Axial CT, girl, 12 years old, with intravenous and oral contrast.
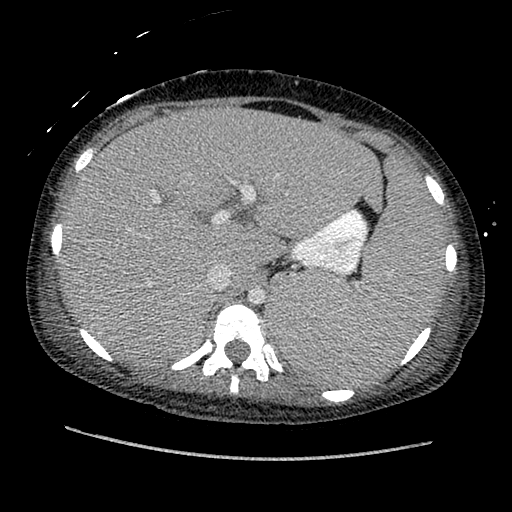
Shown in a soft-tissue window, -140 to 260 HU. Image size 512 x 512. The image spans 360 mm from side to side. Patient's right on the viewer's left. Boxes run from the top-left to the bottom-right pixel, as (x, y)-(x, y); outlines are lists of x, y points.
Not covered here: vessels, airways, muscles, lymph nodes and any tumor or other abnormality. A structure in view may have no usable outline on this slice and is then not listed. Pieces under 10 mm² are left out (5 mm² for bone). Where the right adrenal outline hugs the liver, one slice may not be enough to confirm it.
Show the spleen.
Outline (392, 152) (403, 154) (414, 164) (443, 219) (446, 255) (439, 297) (416, 339) (385, 373) (349, 383) (310, 379) (295, 371) (276, 347) (268, 322) (270, 283) (277, 274) (285, 271) (311, 272) (337, 281) (349, 281) (358, 276) (364, 250) (385, 208) (387, 178) (384, 161); 110.8 cm².
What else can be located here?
Spinal canal: outline (232, 340) (242, 340) (246, 342) (250, 348) (248, 356) (242, 361) (233, 361) (224, 352) (225, 345)
Liver: outline (204, 107) (245, 108) (298, 118) (325, 125) (355, 140) (371, 150) (379, 162) (383, 206) (378, 212) (365, 201) (359, 201) (291, 241) (270, 262) (244, 274) (216, 301) (199, 346) (187, 357) (168, 364) (131, 361) (101, 345) (81, 324) (70, 306) (60, 263) (66, 213) (80, 176) (108, 143) (151, 118); 259.4 cm²
Stomach: outline (352, 208) (359, 210) (367, 222) (366, 240) (354, 271) (347, 274) (333, 274) (295, 263) (290, 259) (289, 251) (294, 245); 16.7 cm²
Bones: outline (58, 224) (61, 225) (61, 238) (59, 250) (56, 254) (52, 248) (51, 235) (54, 228); (76, 149)-(92, 170); outline (82, 329) (85, 330) (107, 352) (111, 358) (110, 360) (98, 355) (84, 341) (80, 333) (80, 330); outline (207, 340) (212, 345) (210, 351) (205, 353) (192, 364) (183, 369) (176, 370) (172, 368) (172, 366) (176, 362) (179, 362) (187, 358) (199, 349); outline (234, 304) (245, 306) (259, 320) (262, 320) (258, 325) (264, 344) (269, 344) (281, 365) (282, 370) (278, 371) (268, 364) (267, 379) (265, 381) (257, 378) (254, 369) (247, 369) (242, 366) (242, 362) (248, 357) (251, 350) (249, 345) (240, 337) (225, 342) (221, 347) (223, 355) (232, 363) (230, 367) (219, 367) (211, 375) (205, 375) (203, 372) (205, 361) (216, 348) (213, 336) (217, 317) (222, 310); (230, 375)-(238, 392); outline (339, 389) (349, 389) (353, 393) (347, 399) (338, 402) (329, 400) (322, 395) (326, 391); outline (426, 328) (429, 328) (430, 331) (425, 343) (413, 357) (405, 363) (402, 363) (401, 361) (405, 357) (411, 346) (422, 331); outline (427, 176) (434, 180) (440, 187) (443, 194) (442, 203) (438, 203) (434, 199) (426, 183); outline (449, 245) (452, 246) (456, 253) (456, 262) (454, 268) (451, 271) (446, 267) (446, 254) (447, 247)
Skin surface: outline (234, 68) (310, 78) (368, 98) (414, 127) (451, 171) (479, 232) (485, 293) (475, 331) (455, 370) (436, 390) (378, 411) (322, 423) (252, 425) (204, 421) (166, 413) (108, 393) (65, 371) (41, 346) (28, 313) (26, 267) (40, 196) (63, 149) (88, 122) (128, 94) (201, 70)